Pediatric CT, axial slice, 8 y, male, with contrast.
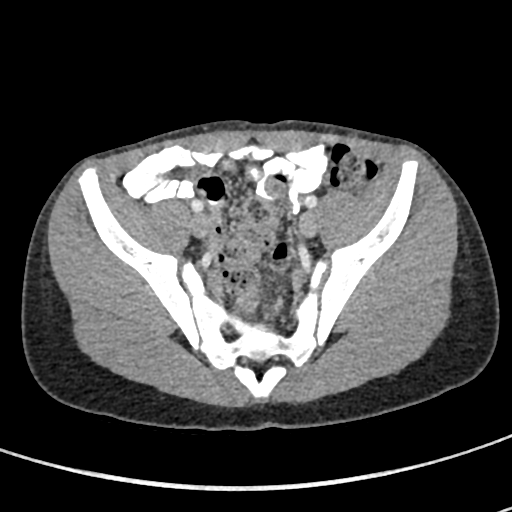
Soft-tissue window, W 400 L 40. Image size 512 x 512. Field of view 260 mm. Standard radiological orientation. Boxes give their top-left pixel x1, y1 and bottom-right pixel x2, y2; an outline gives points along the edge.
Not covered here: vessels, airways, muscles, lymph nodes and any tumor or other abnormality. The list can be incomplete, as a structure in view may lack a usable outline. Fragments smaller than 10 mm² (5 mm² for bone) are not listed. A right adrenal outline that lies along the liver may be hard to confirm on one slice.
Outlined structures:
[{"structure": "small bowel", "location": ["outline [323, 142, 326, 143, 325, 170, 321, 183, 313, 191, 298, 195, 300, 210, 295, 215, 288, 206, 289, 180, 283, 173, 272, 172, 262, 182, 263, 191, 272, 201, 254, 191, 256, 182, 244, 177, 245, 161, 237, 159, 238, 172, 234, 174, 226, 170, 223, 173, 230, 197, 222, 210, 226, 234, 211, 249, 207, 240, 208, 212, 201, 199, 167, 198, 150, 204, 133, 198, 122, 184, 125, 172, 147, 155, 170, 144, 213, 153, 253, 144, 283, 152, 311, 148]"], "area": "area 24.1 cm²"},
{"structure": "large bowel", "location": ["outline [252, 196, 259, 196, 275, 204, 279, 217, 276, 236, 288, 245, 290, 256, 284, 261, 278, 261, 270, 259, 269, 254, 264, 252, 259, 262, 254, 265, 261, 279, 261, 298, 250, 318, 242, 316, 237, 310, 217, 270, 213, 251, 234, 230, 243, 203]", "x1=263 y1=173 x2=287 y2=198", "x1=323 y1=142 x2=377 y2=191"], "area": "area 19.4 cm²"},
{"structure": "bone", "location": ["outline [88, 168, 95, 170, 102, 197, 124, 231, 150, 251, 171, 255, 177, 260, 176, 277, 191, 308, 193, 296, 182, 276, 184, 265, 188, 263, 200, 277, 203, 294, 230, 318, 284, 339, 290, 338, 297, 330, 297, 310, 308, 295, 314, 293, 317, 297, 317, 316, 312, 334, 315, 346, 306, 360, 297, 366, 284, 353, 268, 355, 263, 350, 252, 351, 251, 356, 239, 354, 233, 365, 220, 369, 200, 348, 203, 340, 199, 334, 198, 347, 194, 348, 145, 278, 118, 257, 100, 237, 78, 180] with a hole [227, 319, 243, 334, 231, 344, 227, 344, 219, 332, 219, 325]", "outline [237, 366, 241, 368, 247, 368, 252, 371, 258, 383, 263, 379, 266, 372, 274, 367, 284, 368, 285, 373, 266, 396, 255, 396, 240, 381, 235, 374, 234, 372]", "x1=311 y1=262 x2=326 y2=288", "outline [412, 160, 417, 162, 415, 180, 408, 215, 401, 231, 360, 278, 326, 338, 319, 344, 317, 330, 322, 309, 322, 291, 331, 273, 332, 254, 337, 249, 357, 242, 375, 227, 395, 193, 402, 165]"]},
{"structure": "body surface (skin)", "location": ["outline [219, 120, 323, 122, 400, 138, 429, 153, 450, 175, 469, 203, 493, 268, 499, 328, 495, 348, 484, 368, 467, 383, 418, 405, 362, 421, 307, 429, 161, 429, 80, 411, 49, 395, 30, 371, 21, 335, 26, 255, 37, 218, 49, 195, 62, 177, 88, 156, 178, 128]"]}]